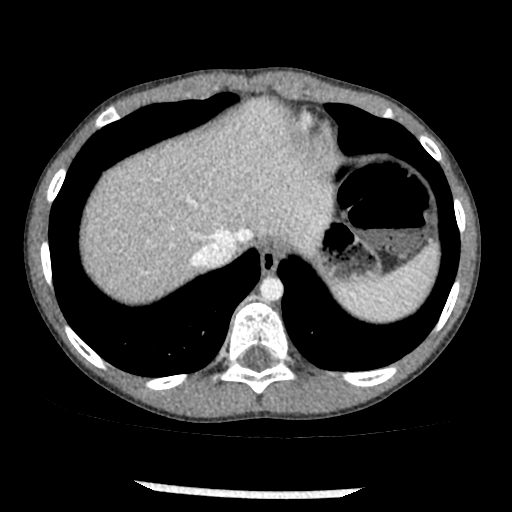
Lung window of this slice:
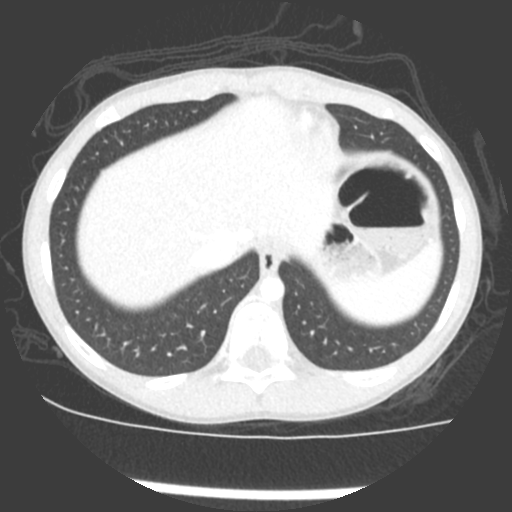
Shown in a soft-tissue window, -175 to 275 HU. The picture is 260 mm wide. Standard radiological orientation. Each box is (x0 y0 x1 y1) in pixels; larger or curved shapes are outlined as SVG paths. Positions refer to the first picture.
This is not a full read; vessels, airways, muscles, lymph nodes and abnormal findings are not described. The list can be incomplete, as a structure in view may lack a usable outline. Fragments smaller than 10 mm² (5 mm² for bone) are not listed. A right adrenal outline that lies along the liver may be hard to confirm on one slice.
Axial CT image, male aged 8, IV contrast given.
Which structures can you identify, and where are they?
[{"structure": "spinal canal", "location": ["(242 344 272 370)"]},
{"structure": "right lung", "location": ["outline M224 92L235 95L236 99L208 119L150 143L102 169L83 202L77 222V257L81 271L98 292L124 308L137 310L159 304L201 276L225 268L250 250L259 257V278L234 307L223 341L208 363L194 371L170 375H139L125 371L95 351L72 328L60 308L52 276L48 236L52 205L76 155L105 126L145 106L206 100Z"]},
{"structure": "left lung", "location": ["outline M328 104H346L402 126L439 165L451 193L459 235L455 276L437 320L410 351L386 365L370 369H325L300 352L284 322V283L278 267L284 260H300L318 278L333 303L352 320L368 326L403 322L419 312L440 275L442 240L438 200L428 178L409 161L391 151H344L338 142L340 126L328 112Z"]},
{"structure": "heart", "location": ["outline M302 104H310L322 110L335 130L334 160L332 165L322 172H315L307 168L294 152L288 139V115L293 108Z"]},
{"structure": "esophagus", "location": ["(262 248 277 273)"]},
{"structure": "liver", "location": ["outline M260 96H271L285 104V134L293 155L307 171L324 175L329 180L332 212L322 228L314 254L311 257L303 254L284 234L262 236L251 229L234 231L218 228L210 240L188 259L194 267H206L205 271L149 301L128 303L106 292L89 274L80 249L82 215L102 176L128 158L200 128L238 104Z"]},
{"structure": "spleen", "location": ["outline M432 243L437 244L439 249L433 281L421 302L405 315L385 321L364 319L346 309L331 291V287L335 285L377 278L409 261Z"]},
{"structure": "stomach", "location": ["outline M334 219L347 224L377 254L380 259L378 274L364 279L339 283L329 280L324 275L319 258L320 239L328 222Z"]},
{"structure": "large intestine", "location": ["outline M368 158L390 159L406 166L420 177L427 189L433 225L427 241L408 257L398 258L370 243L338 206L333 190L335 168L349 160Z"]},
{"structure": "bones", "location": ["(40 243 51 283)", "(47 169 65 201)", "outline M66 327H68L99 357L104 368L98 367L88 361L74 347L67 336L65 331Z", "(96 107 119 126)", "(147 374 185 390)", "outline M255 302L265 304L276 313L285 336L286 356L281 360L265 345H250L235 359V362L256 372L282 362L293 375L290 379L270 382L259 393L245 382L221 378L233 363L229 352L236 315L243 307Z", "(344 368 395 386)", "(420 136 441 159)", "outline M456 282L459 284V290L454 306L444 324L439 329H437L436 328L448 299V296Z", "(454 200 465 231)"]},
{"structure": "skin surface", "location": ["outline M263 67L303 69L384 94L414 114L442 142L465 180L477 213L480 257L475 289L460 325L438 356L408 383L363 409L315 420L248 419L191 423L170 419L106 389L84 373L61 347L44 320L28 283L24 261L28 209L40 176L50 160L78 126L109 98L139 84L187 72Z"]}]